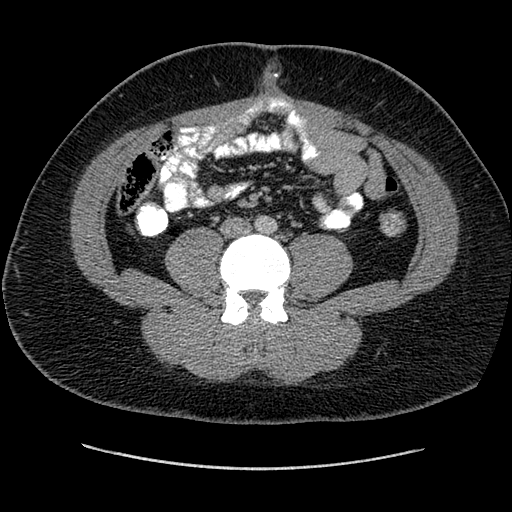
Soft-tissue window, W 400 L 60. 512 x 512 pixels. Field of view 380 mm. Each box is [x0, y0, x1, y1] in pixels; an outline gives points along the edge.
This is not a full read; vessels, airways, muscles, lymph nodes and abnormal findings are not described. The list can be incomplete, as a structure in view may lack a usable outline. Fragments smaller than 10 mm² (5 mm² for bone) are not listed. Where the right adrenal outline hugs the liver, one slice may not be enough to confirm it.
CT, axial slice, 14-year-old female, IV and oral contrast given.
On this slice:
- Small intestine: outline 268,98 287,103 312,126 345,132 363,141 375,154 379,166 378,197 366,200 345,227 327,230 320,223 312,199 319,191 331,206 336,204 338,197 329,175 312,173 300,153 291,149 283,152 234,151 206,158 201,165 199,183 203,187 212,187 253,181 246,191 228,201 175,211 165,231 153,237 140,236 134,224 134,211 147,201 162,201 159,195 161,163 172,151 178,128 186,124 218,124
- Large intestine: outline 166,129 173,131 173,144 160,162 157,175 137,205 124,213 119,213 116,206 117,186 125,168 155,135; [378, 172, 396, 195]; [381, 207, 404, 236]
- Bones: outline 254,234 275,240 288,258 289,276 281,286 284,299 282,307 287,319 276,323 265,321 260,315 260,303 268,292 246,289 238,291 237,294 248,305 248,314 243,321 234,325 221,319 226,308 225,295 229,287 221,277 221,259 234,241
- Skin surface: outline 222,42 313,44 369,56 420,86 445,110 464,135 501,193 510,218 511,240 509,297 491,354 469,391 419,411 365,421 304,421 268,425 216,423 139,413 96,403 52,382 21,350 2,298 1,271 28,195 46,163 81,118 130,75 170,54